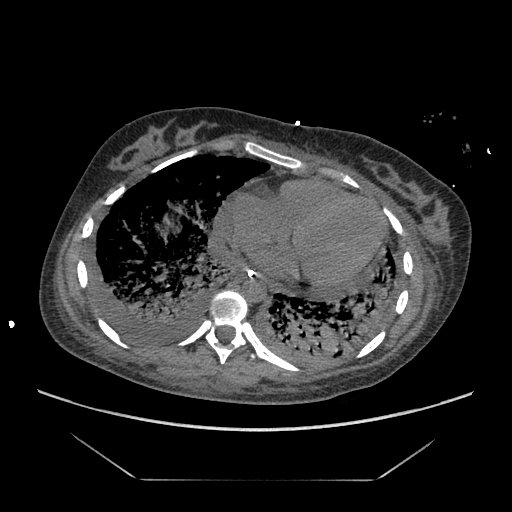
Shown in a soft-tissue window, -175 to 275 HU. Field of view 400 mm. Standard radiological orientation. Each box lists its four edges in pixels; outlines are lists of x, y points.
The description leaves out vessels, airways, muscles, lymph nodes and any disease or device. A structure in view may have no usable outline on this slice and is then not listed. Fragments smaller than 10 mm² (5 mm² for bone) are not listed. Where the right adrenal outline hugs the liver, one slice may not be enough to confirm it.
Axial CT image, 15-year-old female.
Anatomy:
- Spinal canal: left=217, top=325, right=234, bottom=341
- Right lung: outline (201, 154) (249, 158) (263, 162) (267, 168) (230, 192) (210, 218) (205, 216) (197, 201) (168, 200) (167, 209) (153, 228) (166, 244) (182, 231) (182, 221) (189, 221) (195, 231) (187, 237) (189, 246) (185, 257) (152, 260) (142, 271) (147, 275) (144, 279) (126, 283) (106, 281) (96, 257) (96, 236) (113, 204) (149, 175); about 61.4 cm² on this slice
- Heart: outline (279, 174) (319, 178) (353, 190) (380, 205) (386, 219) (385, 234) (376, 254) (362, 270) (326, 286) (291, 283) (274, 278) (220, 242) (214, 231) (214, 222) (225, 200) (248, 182); about 88.7 cm² on this slice
- Esophagus: left=239, top=265, right=260, bottom=282; about 1.9 cm² on this slice
- Right breast: outline (184, 108) (237, 110) (244, 114) (245, 126) (239, 131) (152, 159) (116, 179) (104, 177) (93, 166) (92, 161) (99, 148) (128, 124) (151, 114); about 34.8 cm² on this slice
- Left breast: outline (358, 137) (373, 139) (394, 149) (455, 194) (469, 221) (470, 239) (466, 249) (446, 253) (434, 247) (416, 221) (390, 194) (348, 162) (348, 146); about 38.6 cm² on this slice
- Liver: left=155, top=210, right=182, bottom=241; about 4.0 cm² on this slice
- Skeleton: left=77, top=262, right=87, bottom=286; left=82, top=219, right=93, bottom=237; outline (100, 320) (106, 323) (117, 334) (122, 345) (115, 342) (103, 331) (99, 324); left=106, top=188, right=123, bottom=203; outline (188, 152) (193, 153) (173, 161) (160, 169) (155, 171) (154, 170) (163, 162); outline (206, 321) (209, 321) (211, 323) (213, 333) (217, 339) (215, 345) (220, 348) (226, 348) (230, 351) (223, 362) (220, 361) (218, 353) (206, 338) (210, 331) (208, 329) (193, 341) (182, 344) (182, 342) (191, 336); outline (226, 291) (237, 293) (245, 301) (246, 311) (241, 319) (241, 322) (247, 323) (261, 343) (272, 353) (292, 365) (295, 368) (294, 370) (285, 369) (260, 357) (247, 339) (244, 343) (238, 346) (235, 346) (232, 343) (236, 334) (235, 328) (232, 325) (219, 325) (215, 322) (216, 318) (219, 318) (224, 314) (228, 306) (234, 301) (231, 298) (226, 297) (220, 299) (216, 298) (219, 294); outline (249, 143) (258, 145) (281, 156) (291, 158) (297, 161) (299, 165) (297, 167) (289, 167) (286, 165) (273, 162) (260, 155) (251, 153) (246, 148) (247, 144); left=344, top=176, right=356, bottom=185; outline (380, 333) (383, 333) (382, 340) (372, 350) (360, 356) (359, 354) (361, 350); left=385, top=210, right=401, bottom=232; left=396, top=291, right=407, bottom=313; left=403, top=253, right=412, bottom=273
- Outer skin contour: outline (203, 106) (229, 108) (282, 122) (367, 136) (416, 162) (448, 185) (461, 200) (471, 228) (463, 286) (437, 332) (414, 357) (391, 375) (364, 389) (323, 401) (291, 405) (227, 403) (145, 387) (73, 355) (53, 338) (40, 311) (42, 266) (60, 217) (93, 157) (109, 137) (138, 118) (164, 110)